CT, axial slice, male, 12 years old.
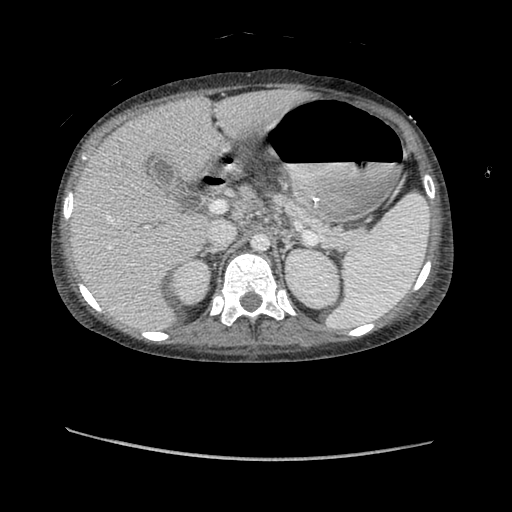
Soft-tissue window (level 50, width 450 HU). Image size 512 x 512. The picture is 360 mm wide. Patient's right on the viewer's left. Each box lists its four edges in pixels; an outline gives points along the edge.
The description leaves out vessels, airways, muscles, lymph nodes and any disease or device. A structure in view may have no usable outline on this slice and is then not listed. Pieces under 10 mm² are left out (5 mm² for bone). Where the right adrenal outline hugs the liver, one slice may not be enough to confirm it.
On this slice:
The spinal canal is at left=240, top=293, right=261, bottom=310. Liver: outline (273, 89) (315, 91) (320, 95) (285, 108) (256, 135) (218, 148) (191, 179) (181, 175) (165, 155) (154, 154) (147, 159) (149, 177) (176, 207) (191, 214) (229, 220) (237, 228) (237, 234) (226, 247) (204, 245) (166, 274) (161, 292) (177, 317) (171, 327) (141, 329) (112, 315) (84, 282) (71, 244) (75, 187) (97, 147) (129, 120) (179, 98) (200, 94) (216, 102) (239, 94). Gallbladder at outline (155, 157) (162, 157) (170, 163) (177, 179) (184, 188) (203, 196) (205, 199) (204, 203) (199, 209) (195, 211) (188, 211) (181, 208) (156, 182) (149, 170) (149, 164). Spleen: outline (411, 193) (424, 198) (430, 214) (427, 247) (413, 284) (394, 305) (371, 321) (352, 328) (327, 327) (326, 318) (344, 300) (344, 257) (402, 198). The stomach is at left=212, top=146, right=247, bottom=176; outline (326, 97) (345, 100) (381, 116) (396, 128) (405, 145) (405, 165) (388, 196) (374, 211) (352, 221) (326, 221) (303, 208) (294, 198) (280, 166) (258, 145) (264, 133) (290, 108). Pancreas: outline (279, 192) (308, 215) (317, 220) (333, 226) (365, 228) (366, 231) (361, 237) (344, 250) (339, 252) (328, 251) (322, 247) (317, 234) (313, 230) (292, 220) (272, 199) (272, 195). The duodenum is at left=195, top=170, right=228, bottom=195. Left adrenal gland at outline (284, 236) (290, 236) (302, 244) (289, 248) (285, 252) (283, 259) (281, 255) (284, 246) (282, 237). Right kidney: left=170, top=258, right=211, bottom=305. The left kidney is at outline (297, 248) (317, 250) (335, 264) (339, 275) (340, 290) (337, 300) (332, 305) (321, 309) (308, 307) (289, 288) (285, 278) (285, 260) (288, 254). Skeleton at left=63, top=193, right=72, bottom=218; outline (80, 285) (87, 288) (101, 309) (97, 310) (85, 300) (80, 291); left=142, top=331, right=167, bottom=341; outline (242, 254) (259, 256) (267, 262) (276, 285) (275, 294) (277, 295) (280, 290) (285, 291) (294, 311) (293, 314) (284, 311) (281, 319) (261, 312) (254, 316) (242, 314) (227, 325) (222, 322) (221, 312) (213, 315) (210, 313) (213, 299) (216, 296) (223, 296) (222, 290) (228, 265) with a hole (251, 288) (262, 298) (261, 305) (251, 313) (246, 311) (239, 302) (240, 297); left=349, top=323, right=373, bottom=336; outline (427, 262) (430, 263) (430, 269) (427, 277) (424, 282) (417, 289) (415, 289) (414, 286) (418, 276); left=424, top=175, right=434, bottom=197. Outer skin contour: outline (271, 68) (354, 82) (398, 106) (419, 127) (443, 176) (453, 234) (451, 278) (435, 311) (409, 333) (363, 351) (322, 359) (269, 363) (194, 361) (154, 355) (124, 346) (84, 326) (69, 311) (58, 292) (50, 257) (58, 189) (66, 165) (81, 138) (112, 108) (146, 90) (185, 78).